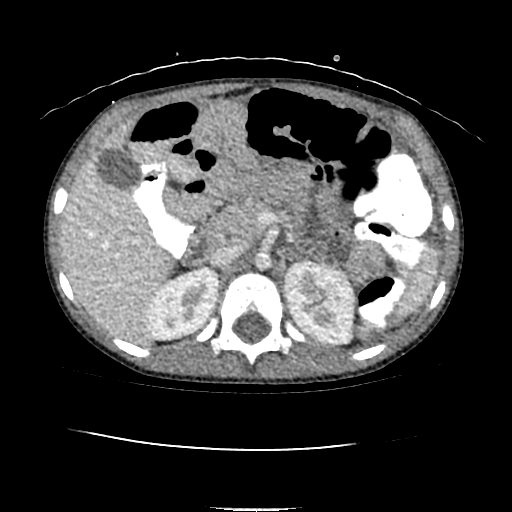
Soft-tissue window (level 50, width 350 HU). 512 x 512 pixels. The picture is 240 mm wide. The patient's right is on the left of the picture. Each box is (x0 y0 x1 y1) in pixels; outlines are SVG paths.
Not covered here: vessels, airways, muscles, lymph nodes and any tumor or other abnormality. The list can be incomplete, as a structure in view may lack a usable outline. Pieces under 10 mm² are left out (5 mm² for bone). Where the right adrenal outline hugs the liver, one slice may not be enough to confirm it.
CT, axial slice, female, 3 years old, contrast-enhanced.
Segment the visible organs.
| Organ or tissue | Where |
|---|---|
| Spinal canal | outline M247 313H255L262 316L268 324L267 333L264 337L255 343H248L242 340L234 330V324L237 318Z |
| Liver | outline M94 153L93 166L98 179L107 187L125 192L134 199L153 239L175 263L147 303L144 327L150 340L148 343L130 341L101 326L81 303L64 266L61 228L66 201L74 180Z; (103 118 132 145) |
| Gallbladder | outline M107 146H118L128 152L134 158L141 173L139 182L135 187L126 190L117 189L106 184L98 176L95 167V158L98 152Z |
| Spleen | (355 319 373 339); outline M429 244L435 246L438 256L437 271L431 289L421 304L408 317L400 323L391 326L389 322L392 314L406 290L422 253Z |
| Pancreas | outline M247 200L261 202L270 208L267 211L258 213L256 216L257 220L264 225L260 237L250 242L215 247L208 227L211 218L222 209Z |
| Duodenum | outline M203 228H205L209 232L211 239V252L209 259L202 264L187 265L184 263V258L190 239L197 231Z |
| Small intestine | outline M273 86L341 103L376 119L391 133V150L373 165L343 164L334 168L337 194L352 212L353 235L358 241L378 248L386 255L384 269L360 285H355L322 261L298 254L281 210L264 199H236L197 220L174 215L164 204V193L170 179L167 162L164 159L140 161L128 147L135 119L148 108L179 100H234Z |
| Large intestine | outline M157 161L165 163L168 173L167 183L162 191L164 209L172 216L196 225L180 259L175 258L165 250L154 237L140 204L132 194L142 180L143 171L141 165Z; outline M396 152H404L412 158L431 198L433 211L423 234V249L385 327L380 329L358 311L356 299L360 289L371 278L390 269L389 256L379 246L356 236L354 227L358 219L339 194L336 169L348 165L371 168Z |
| Right kidney | outline M198 268H211L218 277L217 295L206 320L197 329L173 339L160 340L150 336L146 328V314L156 292L172 279Z |
| Left kidney | outline M304 260L334 270L351 285L354 294V315L352 334L347 343L331 344L315 339L294 321L286 301L284 281L289 267Z |
| Bones | (54 188 67 213); (59 273 73 299); (114 339 148 356); (197 319 216 341); outline M246 274L263 276L274 285L282 307L279 332L291 343L290 355L280 350H268L259 353L251 362L241 350L222 348L214 353L210 342L218 338L221 333V308L225 294L235 279Z with a hole M257 311L271 322L272 329L261 341L249 345L231 330V325L242 312Z; (287 324 304 341); (353 345 384 360); (430 281 444 307); (442 206 453 229) |
| Skin surface | outline M219 77L315 81L362 91L395 102L410 111L433 139L449 169L459 199L463 223L461 269L453 295L438 322L418 344L392 363L359 377L305 385H214L169 381L140 374L115 361L90 343L65 315L48 277L43 231L50 187L68 150L85 127L119 98L139 91Z |